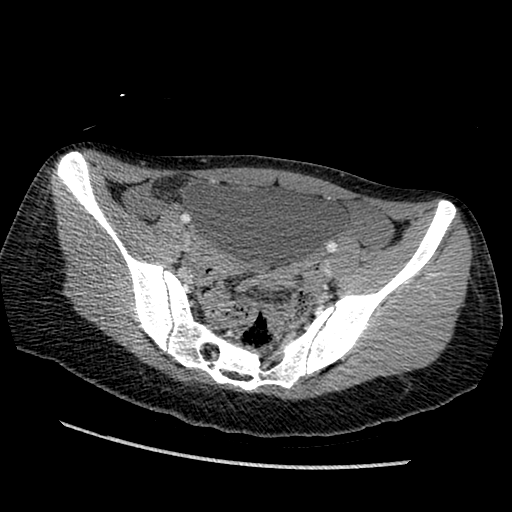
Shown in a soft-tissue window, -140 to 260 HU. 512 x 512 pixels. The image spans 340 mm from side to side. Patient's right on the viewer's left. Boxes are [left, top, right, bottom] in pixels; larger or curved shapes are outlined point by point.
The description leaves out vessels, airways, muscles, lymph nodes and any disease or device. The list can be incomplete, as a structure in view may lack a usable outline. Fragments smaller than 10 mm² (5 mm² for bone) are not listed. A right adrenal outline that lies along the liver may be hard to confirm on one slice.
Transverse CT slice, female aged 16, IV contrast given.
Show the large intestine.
At [122, 181, 166, 220].
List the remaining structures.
Urinary bladder: outline 194,181 226,187 276,188 328,200 345,208 347,222 302,256 285,263 271,264 241,257 213,244 196,227 182,194 184,187
Small intestine: outline 196,234 225,254 273,267 300,260 323,245 325,253 319,263 322,287 302,325 293,331 286,328 280,309 288,298 288,291 260,291 251,287 246,294 252,301 235,335 228,337 224,329 208,327 196,290 192,262 191,250
Rectum: [237, 302, 283, 353]
Bones: outline 70,152 77,152 84,159 94,199 127,253 137,261 160,265 173,274 182,286 187,287 185,294 192,319 216,337 256,354 262,372 271,370 282,361 284,347 307,331 319,308 323,311 332,306 335,309 336,302 346,295 375,293 400,272 419,247 440,201 450,202 455,213 431,257 406,283 392,290 376,306 368,325 341,357 309,374 300,375 288,388 270,383 246,390 231,383 217,382 199,367 185,366 162,349 141,326 134,309 131,274 119,247 57,173 61,159 with a hole 205,343 218,347 220,355 215,361 205,360 200,353 with a hole 221,369 251,375 252,378 247,382 232,380 223,376
Skin surface: outline 85,141 158,156 253,154 284,158 327,166 387,186 432,190 453,196 466,206 481,230 501,301 501,325 479,379 468,391 437,409 355,433 336,437 262,438 195,427 137,407 51,361 27,353 14,338 1,296 1,242 42,165 59,149